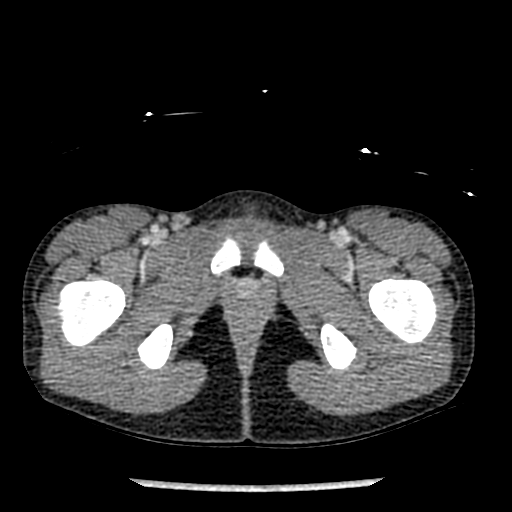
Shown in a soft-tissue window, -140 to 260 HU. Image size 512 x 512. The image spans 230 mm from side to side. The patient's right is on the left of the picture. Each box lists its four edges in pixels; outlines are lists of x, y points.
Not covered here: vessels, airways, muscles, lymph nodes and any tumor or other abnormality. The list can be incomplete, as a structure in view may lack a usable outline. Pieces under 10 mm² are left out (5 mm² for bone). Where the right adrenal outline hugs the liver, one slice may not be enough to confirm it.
Axial CT image, 6-year-old female, IV and oral contrast given.
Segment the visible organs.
The right proximal femur is at outline (70, 282) (109, 283) (118, 287) (124, 297) (123, 307) (117, 317) (85, 344) (73, 344) (67, 335) (67, 324) (62, 309) (62, 294) (66, 285). Left proximal femur at outline (386, 281) (417, 282) (422, 284) (429, 293) (432, 299) (432, 320) (426, 333) (419, 339) (412, 340) (398, 335) (372, 311) (370, 293) (374, 287). The other bones are at left=137, top=324, right=172, bottom=369; left=211, top=239, right=240, bottom=273; outline (262, 242) (265, 242) (269, 249) (275, 254) (281, 262) (284, 269) (280, 275) (278, 276) (255, 265) (255, 254); left=320, top=324, right=356, bottom=370. The skin surface is at outline (240, 190) (266, 192) (315, 211) (360, 205) (393, 206) (418, 212) (435, 222) (463, 256) (474, 293) (473, 358) (456, 394) (432, 413) (389, 431) (348, 443) (291, 449) (159, 443) (98, 426) (50, 403) (31, 377) (22, 347) (24, 278) (32, 255) (48, 231) (66, 216) (91, 206) (127, 203) (185, 209).